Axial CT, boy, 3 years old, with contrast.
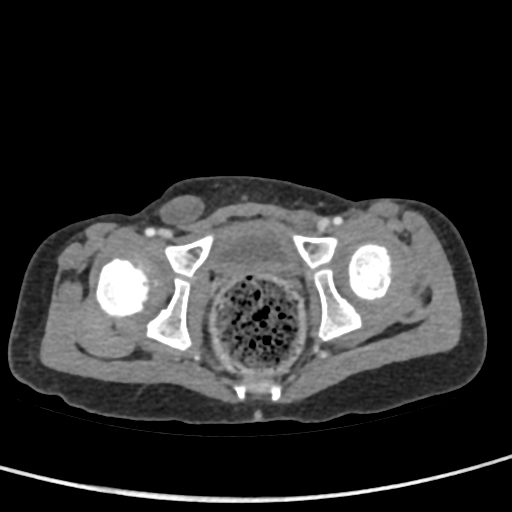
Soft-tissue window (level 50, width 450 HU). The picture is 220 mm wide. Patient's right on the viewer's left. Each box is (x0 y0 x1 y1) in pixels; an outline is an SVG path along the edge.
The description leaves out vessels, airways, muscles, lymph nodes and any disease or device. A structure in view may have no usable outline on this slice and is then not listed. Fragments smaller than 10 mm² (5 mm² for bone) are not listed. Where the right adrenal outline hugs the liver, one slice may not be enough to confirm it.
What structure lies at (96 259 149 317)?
Head of the right femur.
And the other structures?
Gonad: (160 196 203 224)
Bladder: outline M252 221H267L283 231L295 253L298 266L295 273L265 269L218 270L210 267L212 253L224 231L234 224Z
Rectum: outline M247 272L270 273L285 279L304 304L306 335L301 352L288 369L275 376L248 377L230 372L210 343L209 316L218 291L231 278Z
Upper left femur: (349 244 392 299)
Remaining bones: outline M179 278L184 280L189 286L185 310V324L190 341L188 346L183 349L173 347L148 335V325L169 305L175 292V281Z; (166 237 211 276); (294 236 336 267); outline M320 270H328L331 273L337 293L353 308L360 319L358 327L329 339H324L320 336L322 303L315 282V275Z
Body surface (skin): outline M230 175L284 180L356 199L414 200L444 215L465 244L481 297L486 348L476 374L453 391L378 413L319 423L238 425H189L105 417L38 392L17 378L10 366L8 344L18 295L32 256L49 236L81 220L137 210L184 180Z